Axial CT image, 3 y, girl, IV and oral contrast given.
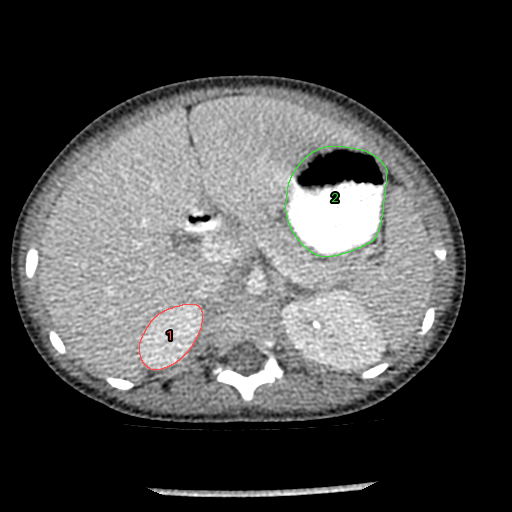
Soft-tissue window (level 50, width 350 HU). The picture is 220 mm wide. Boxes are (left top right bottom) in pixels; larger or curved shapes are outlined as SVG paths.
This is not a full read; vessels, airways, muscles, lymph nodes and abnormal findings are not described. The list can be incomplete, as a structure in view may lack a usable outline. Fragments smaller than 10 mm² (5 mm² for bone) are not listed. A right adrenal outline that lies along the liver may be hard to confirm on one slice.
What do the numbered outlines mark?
1: right kidney
2: stomach
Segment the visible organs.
- Vertebral canal: (228 343 262 374)
- Liver: outline M238 96L278 98L317 112L354 132L366 148L329 144L308 152L292 170L281 209L268 226H249L236 221L207 195L193 202L171 228L170 243L184 258L221 267L226 275L225 284L210 297L167 305L148 320L136 347L137 358L147 371L146 377L124 379L92 369L63 341L39 288L42 243L56 200L79 172L135 126L175 106H182L189 114L193 107L207 100Z
- Spleen: outline M395 186L409 192L419 211L431 249L433 284L411 336L403 347L393 351L384 326L352 289L351 282L355 275L382 259L387 237L386 201L389 191Z
- Stomach: outline M325 146L365 150L376 156L387 170L383 211L376 237L361 247L333 256H319L303 246L292 232L285 211L287 186L295 168L308 154Z
- Pancreas: outline M277 221L287 228L305 251L320 259L353 254L380 239L381 252L373 264L356 271L343 283L331 288L313 287L301 281L265 239L260 238L257 241L255 254L248 257L240 251L230 234V228L234 224L266 229L272 227Z
- Duodenum: (182 206 223 234)
- Right kidney: outline M182 304H196L201 308L202 322L199 333L189 350L175 363L161 369H150L142 362L139 354V342L142 334L158 313Z
- Left kidney: outline M332 291H344L356 297L383 333V356L363 369L340 371L314 360L292 342L284 327L282 313L286 304Z
- Bone: (26 249 37 277); (50 331 65 353); (107 377 132 389); outline M271 357L275 360L277 366L281 370V376L276 377L272 382H266L257 386L254 389L251 398L248 400L242 396V394L235 386L219 381L217 378L220 373L218 371L216 372V370L219 368L222 371L228 369L231 370L244 377L256 374L264 369L265 365Z; (363 363 387 377); (421 308 434 333); (437 252 444 256)
- Body surface (skin): outline M222 75L294 78L325 86L356 100L387 122L415 150L443 188L455 211L465 249V282L453 328L437 354L420 372L371 407L341 417L287 423H173L140 419L106 407L66 383L41 357L23 325L11 280L12 239L21 209L48 165L76 134L117 104L166 84Z